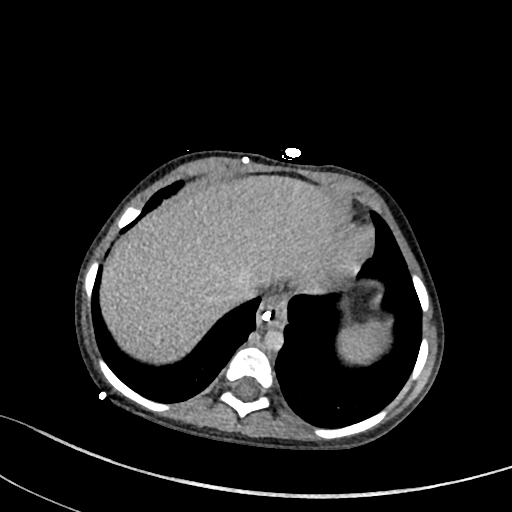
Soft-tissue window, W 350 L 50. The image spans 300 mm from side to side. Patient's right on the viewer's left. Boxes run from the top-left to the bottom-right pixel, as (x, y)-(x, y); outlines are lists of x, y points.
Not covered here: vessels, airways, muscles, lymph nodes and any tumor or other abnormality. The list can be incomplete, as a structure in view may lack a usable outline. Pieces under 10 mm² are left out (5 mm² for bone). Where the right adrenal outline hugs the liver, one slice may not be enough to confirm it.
CT, axial slice, boy, 3 years old, contrast given.
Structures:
- Right lung: outline (95, 294) (99, 315) (114, 346) (133, 366) (144, 370) (159, 370) (182, 362) (228, 313) (257, 299) (255, 327) (200, 391) (180, 401) (158, 401) (126, 384) (106, 362) (96, 340) (92, 318); outline (174, 184) (179, 184) (177, 190) (174, 193) (170, 193) (166, 197) (162, 197) (161, 200) (154, 207) (148, 211) (144, 211) (147, 202) (158, 191) (163, 190) (166, 187)
- Liver: outline (262, 175) (305, 181) (337, 201) (337, 222) (320, 259) (331, 286) (323, 291) (305, 292) (281, 281) (221, 315) (183, 357) (168, 363) (147, 363) (133, 357) (115, 340) (99, 303) (102, 270) (117, 240) (161, 204) (188, 188) (201, 183)
- Spinal canal: outline (245, 376) (251, 376) (256, 378) (261, 386) (261, 392) (259, 396) (250, 401) (242, 401) (237, 398) (233, 393) (233, 387) (235, 382) (238, 379)
- Esophagus: outline (275, 290) (285, 290) (289, 293) (289, 298) (285, 312) (284, 326) (280, 330) (257, 327) (256, 313) (258, 308) (263, 298) (268, 293)
- Left lung: outline (374, 214) (389, 229) (419, 301) (419, 348) (407, 378) (394, 397) (378, 411) (346, 425) (315, 425) (290, 406) (276, 374) (276, 360) (286, 341) (284, 330) (290, 323) (288, 306) (296, 297) (330, 302) (335, 328) (329, 346) (329, 364) (334, 374) (358, 374) (392, 355) (398, 332) (396, 310) (384, 304) (388, 286) (381, 277) (363, 273) (365, 264) (376, 249)
- Heart: outline (341, 203) (354, 204) (361, 209) (370, 219) (375, 229) (371, 255) (359, 266) (346, 286) (341, 286) (331, 280) (323, 265) (324, 254) (340, 224)
- Spleen: outline (375, 319) (381, 320) (389, 331) (390, 339) (387, 348) (369, 364) (351, 363) (345, 360) (340, 355) (337, 346) (337, 336) (339, 331) (351, 324)
- Skeleton: (86, 265)-(97, 292); outline (102, 364) (104, 364) (123, 384) (136, 394) (146, 400) (156, 404) (161, 404) (165, 406) (165, 408) (160, 411) (151, 409) (122, 393) (108, 380) (102, 370); (119, 208)-(138, 226); outline (225, 393) (229, 393) (236, 399) (244, 403) (254, 402) (261, 398) (264, 398) (267, 401) (267, 405) (258, 409) (254, 409) (244, 415) (240, 415) (232, 406) (223, 400) (222, 396); outline (247, 348) (255, 348) (259, 350) (267, 359) (271, 377) (271, 382) (269, 385) (262, 385) (251, 375) (243, 375) (236, 379) (230, 379) (227, 376) (230, 365) (236, 355) (241, 350); outline (381, 413) (383, 414) (383, 416) (378, 422) (362, 431) (338, 437) (323, 437) (318, 434) (319, 430) (338, 430) (356, 424); (414, 277)-(427, 308); (414, 342)-(427, 376)
- Outer skin contour: outline (208, 150) (254, 153) (287, 164) (324, 164) (346, 168) (380, 185) (404, 214) (427, 265) (439, 302) (443, 352) (435, 378) (422, 399) (399, 423) (377, 439) (343, 449) (280, 449) (217, 441) (165, 427) (122, 409) (107, 400) (106, 393) (100, 392) (96, 386) (82, 357) (76, 333) (76, 285) (84, 257) (117, 206) (144, 178) (179, 156)